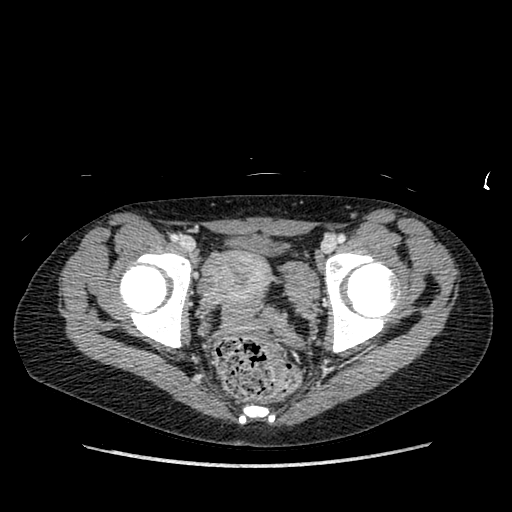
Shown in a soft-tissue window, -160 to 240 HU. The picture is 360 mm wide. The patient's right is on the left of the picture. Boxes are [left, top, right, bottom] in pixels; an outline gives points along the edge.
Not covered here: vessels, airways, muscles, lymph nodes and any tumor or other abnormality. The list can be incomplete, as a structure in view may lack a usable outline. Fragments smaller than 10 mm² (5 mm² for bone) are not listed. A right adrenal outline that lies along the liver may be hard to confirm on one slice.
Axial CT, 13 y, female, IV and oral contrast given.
On this slice:
[{"structure": "large intestine", "location": ["outline 266,308 275,309 282,314 301,339 303,345 300,348 291,347 281,341 270,327 261,333 257,331 261,329 263,326 261,314 262,311", "outline 290,290 298,292 305,298 307,302 307,315 305,317 298,315 293,309 287,297 287,293"], "area": "6.5 cm²"},
{"structure": "urinary bladder", "location": ["outline 221,316 254,317 258,319 260,327 252,329 224,326 221,323", "outline 239,235 262,235 275,242 285,244 287,248 276,255 267,255 258,251 242,247 226,247 223,244 223,242 226,239"], "area": "6.5 cm²"},
{"structure": "rectum", "location": ["outline 229,334 251,334 271,342 284,359 295,364 300,370 302,381 296,391 283,399 259,405 244,403 232,397 221,384 212,360 214,342"], "area": "23.7 cm²"},
{"structure": "uterus and cervix", "location": ["outline 236,250 253,252 263,257 269,265 270,281 265,293 254,308 247,313 234,315 224,311 212,300 208,290 207,275 217,256"], "area": "16.2 cm²"},
{"structure": "right femoral head", "location": ["outline 144,266 153,268 160,274 164,283 164,295 160,302 151,309 136,310 128,306 123,301 120,295 120,285 124,276 130,270"], "area": "7.9 cm²"},
{"structure": "left femoral head", "location": ["outline 370,264 379,264 388,268 397,278 399,285 399,296 395,305 388,312 378,316 367,316 358,312 354,308 348,294 350,277 358,269"], "area": "10.8 cm²"},
{"structure": "other bones", "location": ["outline 163,253 174,253 186,259 190,264 189,283 181,309 180,345 178,347 166,345 143,334 137,328 131,316 131,313 135,310 151,314 165,305 172,296 174,281 166,271 155,264 138,261 144,254", "[239, 415, 245, 423]", "outline 248,406 260,406 266,408 268,412 263,416 257,414 254,417 250,417 244,412 244,408", "[268, 415, 274, 422]", "outline 341,253 368,255 372,259 369,264 363,263 353,267 341,279 338,291 343,304 355,314 379,317 384,322 376,334 352,347 335,352 333,350 334,315 331,312 333,310 325,278 325,268 329,258"]},
{"structure": "skin surface", "location": ["outline 232,194 321,194 371,198 400,205 450,230 474,256 491,295 491,338 476,368 444,395 372,429 334,441 279,451 253,451 252,447 217,445 166,433 48,387 30,374 14,338 16,309 37,269 64,239 92,220 127,204"]}]